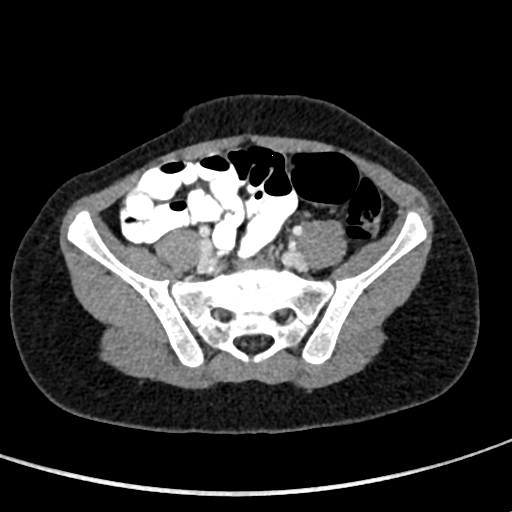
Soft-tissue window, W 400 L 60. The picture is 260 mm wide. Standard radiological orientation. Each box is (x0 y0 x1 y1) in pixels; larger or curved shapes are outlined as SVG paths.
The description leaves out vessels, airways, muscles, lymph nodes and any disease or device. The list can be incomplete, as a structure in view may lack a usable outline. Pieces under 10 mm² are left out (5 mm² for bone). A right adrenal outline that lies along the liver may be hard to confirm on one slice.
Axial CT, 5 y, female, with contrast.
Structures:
| Organ or tissue | Where |
|---|---|
| Small intestine | outline M249 144L270 146L287 156L286 176L299 203L278 235L264 249L250 259L217 255L210 236L213 225L209 222L177 227L153 243L147 242L146 223L128 209L122 198L147 170L171 159L197 158Z |
| Large intestine | (119 205 144 243); outline M314 150L344 152L379 188L383 200L382 214L378 233L373 239L350 241L338 233L308 225L318 220L339 221L346 214L343 206L309 203L296 194L288 174V161L296 152Z |
| Bones | outline M82 212L89 215L99 237L120 263L141 276L164 280L170 285L204 282L258 269L286 271L305 280L335 284L374 265L392 246L409 214L419 217L425 236L361 291L343 321L329 356L323 361L312 363L306 360L304 349L326 311L325 302L297 341L263 359L257 357L274 342L269 334L244 333L235 337L234 346L245 356L239 358L215 347L185 318L202 356L198 365L189 366L179 358L147 300L131 284L69 239V228Z with a hole M211 305L229 309L234 318L227 324L219 323L209 313Z with a hole M283 307H291L296 313V318L286 326L276 324L270 317L273 311Z |
| Skin surface | outline M243 93L298 94L331 102L398 144L426 169L463 228L479 277V331L465 371L442 395L412 409L354 425L291 433H161L100 423L63 410L31 380L12 334L10 278L23 236L48 198L67 180L143 142L199 104Z |